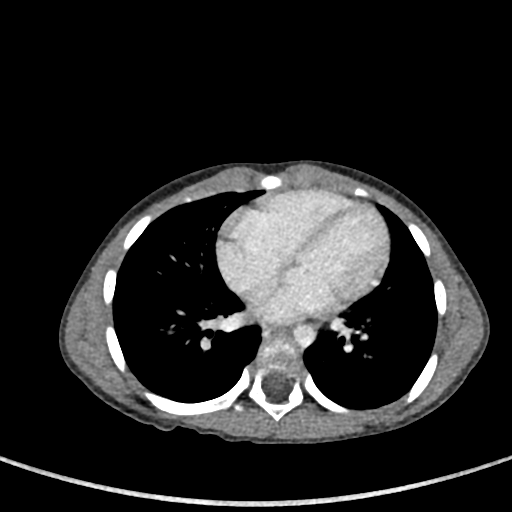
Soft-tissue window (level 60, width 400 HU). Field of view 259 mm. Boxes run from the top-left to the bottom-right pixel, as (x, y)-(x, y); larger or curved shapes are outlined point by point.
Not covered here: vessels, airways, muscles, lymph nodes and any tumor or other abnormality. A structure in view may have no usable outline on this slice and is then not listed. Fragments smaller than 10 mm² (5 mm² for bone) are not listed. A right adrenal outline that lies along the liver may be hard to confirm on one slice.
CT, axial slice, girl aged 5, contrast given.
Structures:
| Label | Position |
|---|---|
| Spinal canal | (262, 372)-(292, 399) |
| Right lung | outline (227, 192) (255, 194) (226, 215) (215, 231) (213, 242) (219, 275) (241, 306) (229, 313) (217, 313) (206, 318) (200, 316) (192, 321) (198, 330) (197, 342) (203, 355) (212, 349) (212, 341) (218, 331) (229, 334) (255, 326) (259, 330) (259, 342) (252, 359) (226, 391) (202, 401) (177, 401) (147, 387) (126, 361) (114, 325) (116, 279) (129, 250) (155, 220) (178, 206) with a hole (171, 323) (176, 323) (177, 329) (180, 326) (185, 329) (170, 336) (159, 331) (160, 327) |
| Left lung | outline (384, 209) (400, 220) (423, 256) (433, 286) (435, 335) (425, 364) (404, 393) (376, 407) (348, 407) (322, 392) (306, 366) (304, 353) (321, 335) (328, 334) (336, 342) (341, 339) (341, 350) (345, 354) (354, 350) (356, 342) (364, 344) (370, 338) (368, 330) (373, 324) (369, 312) (358, 325) (349, 319) (368, 302) (381, 284) (392, 258) (392, 231) (382, 212) |
| Heart | outline (294, 186) (325, 188) (373, 205) (389, 237) (387, 265) (377, 283) (337, 313) (309, 324) (259, 319) (227, 285) (216, 258) (217, 235) (231, 213) (267, 192) |
| Esophagus | (272, 324)-(294, 336) |
| Bones | (104, 271)-(115, 301); outline (110, 328) (113, 330) (115, 334) (123, 357) (123, 367) (121, 368) (114, 361) (106, 340) (106, 332); (124, 217)-(149, 247); outline (244, 371) (246, 371) (249, 376) (248, 385) (237, 395) (229, 405) (214, 411) (189, 415) (175, 414) (160, 409) (148, 398) (148, 395) (152, 394) (174, 402) (185, 404) (205, 402) (222, 396) (228, 392) (238, 382); outline (259, 373) (261, 374) (260, 387) (267, 402) (271, 404) (285, 404) (289, 400) (292, 390) (297, 385) (301, 391) (301, 400) (299, 403) (287, 411) (281, 417) (275, 419) (250, 395) (250, 391) (254, 380); (262, 176)-(280, 188); outline (308, 377) (326, 398) (339, 406) (342, 410) (334, 411) (322, 405) (307, 390) (305, 382); outline (433, 356) (436, 358) (436, 364) (431, 378) (421, 392) (413, 399) (410, 399) (410, 392) (414, 384) (428, 361); (410, 225)-(429, 253); (434, 282)-(445, 312) |
| Skin surface | outline (294, 160) (340, 164) (378, 178) (417, 205) (443, 235) (477, 289) (489, 324) (483, 353) (461, 385) (437, 408) (398, 429) (308, 445) (232, 442) (186, 429) (161, 429) (125, 415) (96, 396) (65, 362) (59, 344) (59, 329) (78, 279) (111, 228) (144, 197) (191, 172) (228, 163) |